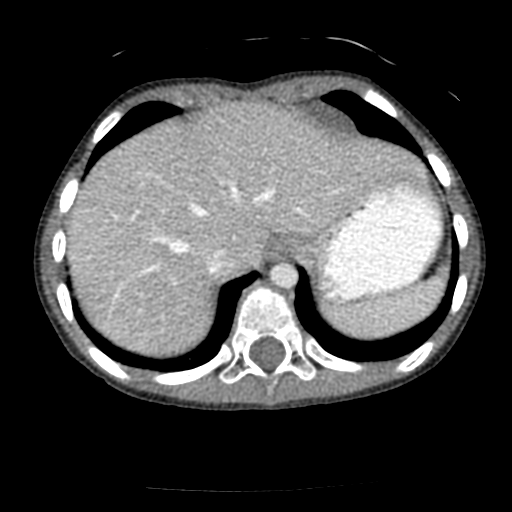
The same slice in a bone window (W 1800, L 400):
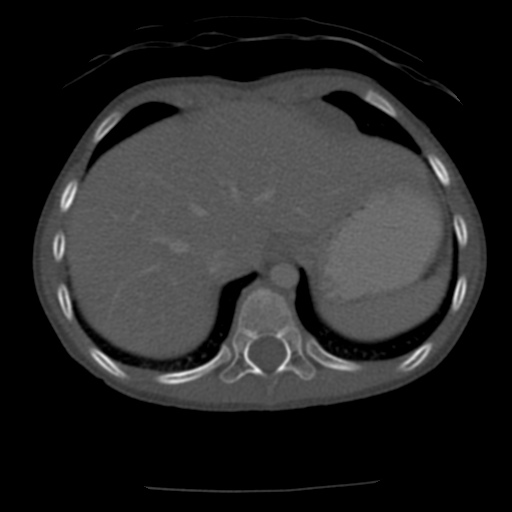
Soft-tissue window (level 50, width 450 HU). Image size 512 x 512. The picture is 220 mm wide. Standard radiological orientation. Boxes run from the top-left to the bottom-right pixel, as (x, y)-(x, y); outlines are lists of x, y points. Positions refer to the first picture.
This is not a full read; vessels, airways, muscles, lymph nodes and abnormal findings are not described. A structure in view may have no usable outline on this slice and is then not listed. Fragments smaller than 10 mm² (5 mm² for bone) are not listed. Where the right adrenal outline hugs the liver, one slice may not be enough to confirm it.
CT, axial slice, 5 y, male, with intravenous and oral contrast.
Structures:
- Liver: outline (226, 102) (281, 104) (310, 114) (339, 130) (392, 144) (408, 151) (422, 163) (427, 182) (408, 173) (394, 175) (356, 195) (314, 235) (274, 233) (267, 240) (263, 259) (257, 266) (225, 279) (218, 286) (210, 322) (197, 341) (167, 355) (134, 351) (98, 330) (84, 314) (76, 296) (68, 241) (78, 196) (94, 166) (120, 144) (160, 123)
- Right lung: outline (149, 102) (168, 104) (176, 110) (171, 115) (155, 121) (119, 141) (93, 160) (92, 157) (94, 151) (102, 139) (131, 110); outline (249, 275) (252, 275) (252, 277) (241, 289) (235, 302) (231, 323) (225, 338) (213, 355) (207, 358) (198, 357) (196, 355) (197, 350) (207, 339) (214, 326) (222, 289) (229, 282)
- Spinal canal: (250, 338)-(284, 369)
- Esophagus: (274, 235)-(299, 253)
- Left lung: outline (303, 275) (307, 281) (313, 308) (320, 321) (338, 336) (356, 344) (376, 344) (399, 336) (424, 323) (438, 313) (443, 306) (444, 308) (437, 324) (427, 337) (404, 353) (394, 356) (381, 356) (377, 353) (358, 352) (355, 349) (351, 352) (346, 350) (342, 352) (332, 351) (326, 348) (303, 325) (296, 310) (296, 292); outline (338, 91) (354, 94) (395, 120) (412, 138) (416, 145) (416, 150) (390, 139) (370, 135) (361, 131) (355, 121) (346, 112) (327, 101) (326, 97) (329, 94)
- Stomach: outline (402, 177) (423, 185) (435, 197) (441, 210) (443, 232) (430, 265) (415, 282) (389, 293) (352, 302) (325, 300) (318, 291) (314, 274) (312, 248) (315, 241) (361, 195) (383, 182)
- Spleen: outline (446, 258) (449, 269) (441, 298) (425, 317) (396, 333) (374, 339) (349, 336) (333, 326) (323, 316) (316, 303) (318, 300) (337, 305) (356, 304) (399, 292) (432, 276)
- Skeleton: (52, 231)-(65, 261); (57, 284)-(72, 320); (59, 179)-(77, 212); (88, 347)-(127, 378); (93, 112)-(119, 142); outline (223, 345) (225, 345) (231, 353) (229, 359) (223, 361) (197, 379) (181, 384) (164, 384) (160, 383) (155, 379) (156, 376) (162, 374) (182, 372) (197, 368) (213, 359) (219, 353); outline (258, 288) (270, 290) (283, 297) (301, 336) (303, 356) (315, 370) (310, 379) (302, 379) (291, 370) (275, 373) (286, 351) (284, 344) (268, 333) (255, 339) (248, 351) (249, 358) (260, 368) (264, 376) (246, 373) (231, 383) (226, 383) (220, 378) (235, 357) (232, 339) (238, 327) (242, 305); outline (310, 339) (313, 339) (325, 352) (332, 356) (357, 364) (361, 368) (355, 371) (340, 371) (324, 366) (307, 353) (306, 342); (365, 90)-(396, 116); (397, 342)-(432, 371); (428, 154)-(450, 186); (452, 275)-(466, 311); (453, 214)-(468, 247)
- Outer skin contour: outline (313, 69) (351, 73) (379, 86) (429, 133) (459, 173) (479, 217) (485, 254) (479, 293) (459, 335) (437, 363) (414, 379) (380, 393) (336, 403) (287, 409) (218, 411) (155, 403) (116, 389) (85, 367) (66, 348) (46, 314) (36, 287) (36, 231) (45, 203) (63, 168) (99, 117) (116, 100) (137, 87) (171, 78) (199, 76) (247, 81)